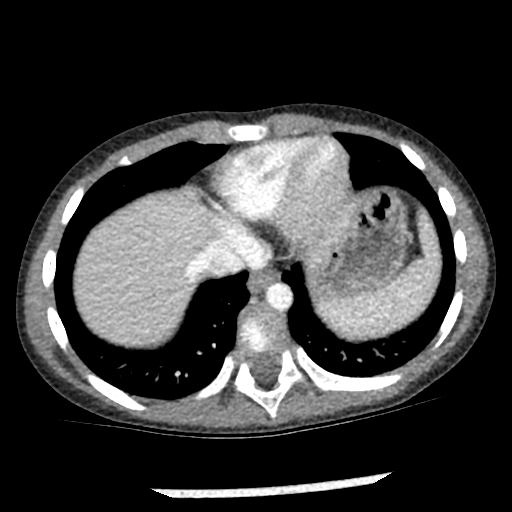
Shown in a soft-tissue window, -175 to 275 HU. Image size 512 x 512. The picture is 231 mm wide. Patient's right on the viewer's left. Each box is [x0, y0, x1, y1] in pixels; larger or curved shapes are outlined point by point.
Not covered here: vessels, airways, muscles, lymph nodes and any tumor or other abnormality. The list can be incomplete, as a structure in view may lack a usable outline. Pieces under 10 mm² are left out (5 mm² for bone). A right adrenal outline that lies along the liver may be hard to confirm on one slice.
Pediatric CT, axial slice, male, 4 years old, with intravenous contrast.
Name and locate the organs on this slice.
Spinal canal: [251, 352, 281, 385]
Right lung: outline 185,142 223,145 225,150 184,181 148,189 111,209 86,231 71,265 71,301 86,332 108,347 132,354 152,354 170,347 180,335 190,306 203,284 238,274 246,275 243,285 249,295 235,315 233,344 214,377 186,393 182,387 175,392 175,397 140,395 107,381 93,371 74,348 58,312 54,288 56,259 74,213 86,193 101,178 113,170 132,166
Left lung: outline 339,134 365,136 398,150 423,175 435,193 453,245 453,292 432,337 401,364 391,368 382,365 369,374 330,371 317,363 294,338 288,315 296,294 283,275 298,271 311,313 336,340 349,346 364,345 376,360 384,362 386,354 381,349 416,324 434,302 444,276 444,250 438,226 417,195 396,183 355,185 351,171 352,156 337,137
Heart: outline 318,133 334,138 347,154 351,188 345,203 324,232 304,248 264,266 248,264 199,206 192,190 194,178 209,165 246,146
Esophagus: [247, 272, 270, 293]
Liver: outline 186,185 190,186 195,203 219,236 185,268 185,281 194,290 174,333 162,343 148,347 128,347 103,338 85,322 74,293 76,264 86,239 97,225 127,205 154,192
Spleen: outline 420,207 431,218 441,259 439,280 430,301 415,320 385,337 363,342 340,338 316,314 314,305 376,292 420,258 423,253 416,220
Stomach: outline 378,187 393,189 407,208 408,243 403,268 374,291 343,298 312,298 303,265 305,251 325,234 352,197
Bones: [42, 250, 55, 286]; [47, 307, 67, 348]; [61, 188, 82, 223]; outline 89,375 95,376 117,388 144,408 141,410 131,409 110,399 92,385 88,378; [120, 156, 130, 164]; outline 228,357 231,358 233,362 233,367 225,384 215,393 199,398 197,396 218,377 225,360; [228, 125, 266, 140]; outline 287,350 301,377 294,381 285,392 277,405 275,416 273,417 260,403 249,395 240,391 237,388 235,381 240,366 245,363 248,367 250,375 253,378 254,387 256,389 263,392 270,392 276,389 280,385 278,376 282,368 282,354; [241, 320, 267, 350]; outline 298,348 301,348 305,354 319,367 327,372 339,376 350,378 373,378 399,375 400,377 395,382 378,389 357,391 331,389 325,390 315,383 298,361; [401, 144, 424, 169]; outline 460,291 462,295 462,301 455,321 447,335 436,346 436,343 441,336 442,323 456,293; [438, 187, 456, 215]; [454, 230, 467, 262]
Skin surface: outline 296,103 346,106 397,122 436,146 464,177 484,214 495,259 491,305 467,352 431,385 394,407 360,419 269,435 215,437 130,425 91,413 56,391 37,371 22,345 16,319 16,292 30,232 62,178 102,143 147,122 189,112 247,111